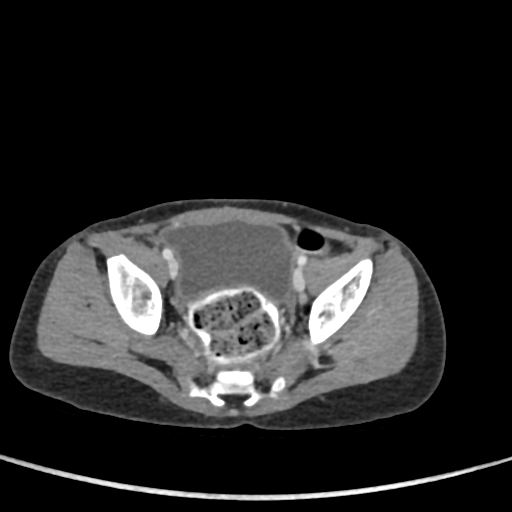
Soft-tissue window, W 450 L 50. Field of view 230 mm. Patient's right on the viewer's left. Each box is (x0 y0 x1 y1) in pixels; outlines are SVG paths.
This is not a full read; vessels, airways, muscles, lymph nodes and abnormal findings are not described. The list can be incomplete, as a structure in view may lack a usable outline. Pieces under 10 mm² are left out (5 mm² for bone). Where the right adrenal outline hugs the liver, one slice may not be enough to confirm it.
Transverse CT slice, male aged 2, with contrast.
Anatomy:
The urinary bladder is at outline M228 218L274 224L286 232L293 247L294 266L290 291L284 303H274L248 285L223 287L185 304L178 298L175 289L178 262L173 250L160 240V231L180 223Z. Large intestine: outline M240 286H247L260 293L269 302V307L257 312L236 328L216 331L202 339L200 338L188 324V306L220 290Z; (294 226 329 254). The rectum is at outline M272 306H275L278 311L280 332L278 340L271 348L249 361L225 365L213 363L206 357L203 345L205 339L219 332L235 330L252 317Z. The bones are at outline M119 255L124 256L139 268L159 292L161 313L157 328L151 333H143L132 328L123 319L112 298L108 262L112 257Z; outline M231 371L246 372L251 376V388L257 395V399L253 403L249 402L250 392L244 388L237 386L223 393L220 396V403L218 404L213 403L206 397L195 395L193 393L195 389L208 391L214 385L218 379V376L221 373Z; (274 380 283 390); outline M364 260L371 264V276L359 304L332 334L320 342H313L310 336L309 319L315 300L324 290Z. The skin surface is at outline M202 198L293 202L374 226L401 241L428 275L443 315L445 361L439 382L429 397L406 413L356 425L297 431L247 427L196 429L121 419L83 410L26 386L12 368L10 343L27 288L46 256L69 237L97 222L156 204Z.